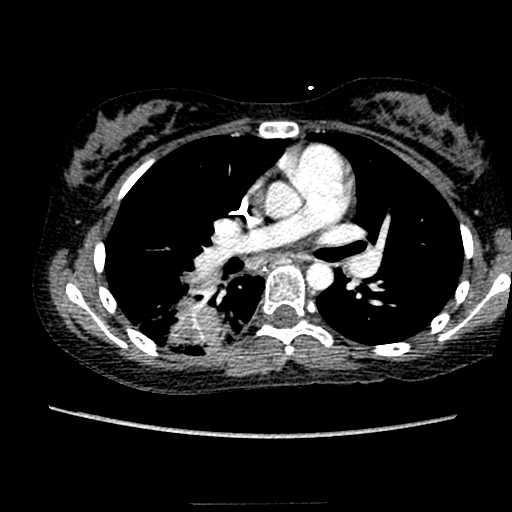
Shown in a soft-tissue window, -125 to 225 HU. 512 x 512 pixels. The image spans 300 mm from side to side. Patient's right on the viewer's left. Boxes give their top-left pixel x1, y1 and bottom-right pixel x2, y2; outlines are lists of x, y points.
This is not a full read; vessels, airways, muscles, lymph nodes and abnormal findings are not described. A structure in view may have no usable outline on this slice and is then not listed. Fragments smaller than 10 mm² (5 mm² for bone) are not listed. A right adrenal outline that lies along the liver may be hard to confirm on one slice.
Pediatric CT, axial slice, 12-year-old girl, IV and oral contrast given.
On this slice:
Vertebral canal: x1=272 y1=305 x2=295 y2=327
Right lung: outline [212, 136, 283, 140, 285, 145, 282, 153, 253, 179, 241, 196, 239, 206, 211, 222, 213, 229, 209, 244, 201, 243, 201, 250, 191, 258, 192, 267, 181, 269, 177, 276, 184, 291, 166, 307, 161, 303, 155, 306, 158, 312, 146, 320, 167, 320, 157, 341, 142, 330, 146, 320, 133, 322, 112, 292, 106, 274, 106, 242, 124, 198, 146, 172, 182, 146] with a hole [164, 244, 173, 249, 170, 252, 147, 253, 140, 249, 162, 247]; x1=223 y1=276 x2=263 y2=320; x1=224 y1=258 x2=242 y2=273; area 62.9 cm²
Left lung: outline [313, 134, 359, 136, 384, 148, 432, 186, 457, 222, 462, 255, 455, 287, 427, 324, 407, 337, 375, 344, 357, 341, 334, 328, 318, 308, 318, 297, 333, 284, 337, 270, 347, 279, 345, 289, 357, 300, 361, 300, 367, 290, 384, 292, 387, 289, 383, 286, 385, 281, 376, 275, 382, 266, 393, 220, 388, 206, 377, 236, 374, 240, 369, 238, 369, 231, 356, 222, 356, 174, 350, 160, 330, 143, 310, 138] with a hole [367, 297, 392, 301, 398, 307, 376, 308, 365, 302]; outline [358, 241, 362, 242, 365, 245, 360, 251, 352, 253, 350, 255, 346, 255, 335, 261, 329, 261, 317, 256, 317, 252, 324, 248, 340, 248, 342, 246, 347, 246]; area 59.1 cm²
Heart: outline [311, 142, 336, 149, 351, 167, 355, 187, 353, 204, 345, 220, 349, 233, 339, 245, 314, 240, 268, 248, 254, 243, 237, 230, 229, 213, 289, 147]; area 33.2 cm²
Esophagus: outline [271, 254, 284, 256, 285, 260, 274, 263, 272, 268, 267, 273, 260, 273, 256, 268, 257, 262, 264, 256]; area 1.2 cm²
Right breast: outline [154, 89, 182, 89, 220, 96, 233, 103, 234, 111, 224, 121, 171, 137, 143, 153, 118, 175, 92, 211, 76, 213, 60, 204, 53, 194, 53, 175, 60, 150, 75, 127, 96, 107, 112, 98]; area 37.5 cm²
Left breast: outline [376, 77, 424, 84, 451, 96, 465, 108, 501, 182, 503, 198, 496, 212, 480, 209, 445, 171, 411, 145, 371, 127, 328, 119, 316, 112, 317, 100, 327, 93, 353, 80]; area 37.4 cm²
Bone: outline [69, 283, 74, 285, 79, 290, 89, 310, 113, 336, 124, 342, 127, 346, 126, 347, 120, 346, 108, 337, 98, 325, 92, 315, 86, 309, 72, 301, 68, 297, 66, 293, 66, 286]; x1=94 y1=244 x2=104 y2=271; x1=99 y1=287 x2=115 y2=312; outline [150, 160, 152, 163, 134, 182, 124, 195, 119, 197, 118, 196, 120, 190, 126, 180, 138, 168]; outline [129, 329, 139, 332, 151, 340, 154, 345, 155, 355, 150, 355, 140, 349, 130, 339, 128, 334]; outline [302, 321, 324, 330, 331, 337, 331, 344, 327, 347, 319, 339, 306, 333, 296, 335, 287, 344, 275, 336, 267, 334, 258, 335, 257, 333, 264, 325, 276, 329, 291, 329]; x1=260 y1=122 x2=297 y2=137; x1=263 y1=266 x2=304 y2=315; x1=376 y1=342 x2=408 y2=356; x1=431 y1=314 x2=448 y2=333; outline [502, 273, 506, 274, 509, 278, 508, 287, 503, 291, 490, 296, 462, 326, 446, 339, 439, 340, 439, 337, 442, 334, 462, 323, 470, 315, 484, 300, 489, 293, 493, 283, 497, 277]; x1=456 y1=281 x2=469 y2=302; x1=460 y1=226 x2=473 y2=257
Body surface (skin): outline [368, 76, 408, 78, 450, 94, 469, 112, 500, 176, 503, 197, 510, 211, 510, 302, 493, 348, 486, 357, 423, 383, 388, 380, 370, 385, 316, 384, 287, 389, 252, 388, 171, 395, 136, 389, 109, 379, 75, 361, 54, 342, 34, 304, 32, 273, 46, 219, 56, 157, 70, 131, 93, 108, 115, 96, 150, 88, 187, 88, 253, 103, 289, 103]